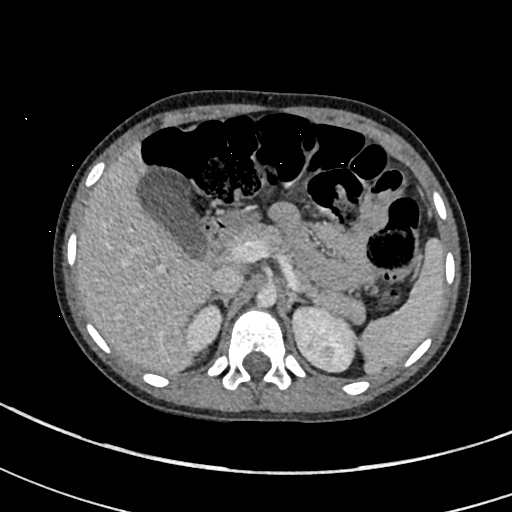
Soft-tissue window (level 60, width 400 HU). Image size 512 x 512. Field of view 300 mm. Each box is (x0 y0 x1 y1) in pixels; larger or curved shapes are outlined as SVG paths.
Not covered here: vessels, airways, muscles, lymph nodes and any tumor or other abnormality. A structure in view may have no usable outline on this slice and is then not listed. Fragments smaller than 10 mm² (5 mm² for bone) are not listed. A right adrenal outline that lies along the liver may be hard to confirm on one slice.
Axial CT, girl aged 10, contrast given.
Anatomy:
[{"structure": "liver", "location": ["outline M135 141L140 168L132 187L135 203L186 259L195 264L208 263L212 269V291L184 329L185 346L195 355L196 361L172 375L144 369L116 352L88 317L77 287V244L84 206L102 173Z"]},
{"structure": "gallbladder", "location": ["outline M153 166L174 170L189 183L188 203L198 215L201 229L211 244L205 261L196 262L188 258L138 204L134 194L135 184L142 173Z"]},
{"structure": "large intestine", "location": ["outline M254 112L294 113L354 128L386 149L389 162L366 187L357 223L351 231H341L299 189L269 187L246 201L222 205L199 194L176 169L165 165H141L140 142L154 130Z", "outline M399 196H409L419 204L418 253L412 272L401 283L399 299L396 303L390 304L380 296L384 282L380 274L365 259L364 246L368 235L387 221L388 205Z"]},
{"structure": "right kidney", "location": ["(186 305 221 352)"]},
{"structure": "duodenum", "location": ["outline M207 215L219 217L229 226L238 228L227 241L224 246V249L217 255L212 252V240L204 231L201 224L202 217Z"]},
{"structure": "right adrenal gland", "location": ["(207 293 235 308)"]},
{"structure": "stomach", "location": ["(223 211 261 226)"]},
{"structure": "pancreas", "location": ["outline M254 223L268 224L280 232L294 263L313 287L325 292L346 294L363 302L366 309L365 321L361 324H356L311 301L304 294L301 284L286 256L280 251L273 250L265 241L247 239L230 247L226 246L238 232Z"]},
{"structure": "spinal canal", "location": ["(243 351 270 377)"]},
{"structure": "small intestine", "location": ["outline M391 167L400 168L406 174L408 187L406 193L389 200L385 220L369 231L363 242V259L377 275V281L367 288L350 291L316 286L298 266L281 230L268 219L267 209L274 202L287 200L298 206L310 222L329 221L347 235L359 223L370 184Z"]},
{"structure": "left adrenal gland", "location": ["outline M284 285L296 295L310 303L294 301L291 304L290 310L287 313H285L287 294L285 292Z"]},
{"structure": "left kidney", "location": ["outline M302 306L327 310L347 321L355 331L357 339L355 356L344 371H324L314 366L299 351L293 334L292 317L294 311Z"]},
{"structure": "spleen", "location": ["outline M433 237L440 241L444 255L443 294L437 317L428 333L408 354L392 365L368 374L364 371L363 355L359 349L360 335L370 322L389 316L408 299L420 275L426 242Z"]},
{"structure": "skeleton", "location": ["(67 234 76 264)", "(86 163 103 185)", "(87 324 109 352)", "(143 374 168 386)", "outline M253 310L264 312L275 320L281 332L284 348L283 362L288 356H292L304 373L303 376H299L285 364L283 368L290 383L284 389L264 379L272 363L261 350L253 349L243 357L241 365L250 377L247 381H241L234 389L225 387L223 383L224 377L231 368L229 362L219 373L214 375L208 373L217 359L224 356L229 360L228 351L234 325L242 315Z", "(343 381 368 394)", "outline M427 339L430 341V344L427 349L415 361L407 366L405 364L409 357Z", "(434 193 446 218)", "(445 253 454 282)"]},
{"structure": "outer skin contour", "location": ["outline M196 90L323 94L364 102L403 123L438 164L457 199L467 229L471 256L469 295L459 330L443 358L426 377L396 400L361 419L324 425L195 419L159 411L141 403L100 371L75 341L58 305L52 268L56 224L68 187L86 157L119 124L162 98Z"]}]